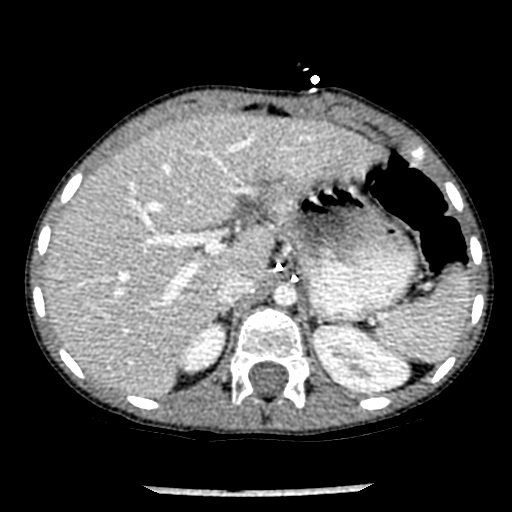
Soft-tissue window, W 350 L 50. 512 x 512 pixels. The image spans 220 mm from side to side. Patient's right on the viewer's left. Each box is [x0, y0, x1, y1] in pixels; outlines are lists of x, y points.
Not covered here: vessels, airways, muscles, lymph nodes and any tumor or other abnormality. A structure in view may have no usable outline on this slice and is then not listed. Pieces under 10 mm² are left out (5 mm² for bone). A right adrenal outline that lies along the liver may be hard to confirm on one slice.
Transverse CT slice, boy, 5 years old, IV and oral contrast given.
Anatomy:
Spinal canal: [251, 363, 286, 395]
Liver: outline 211,114 294,118 336,126 382,146 386,157 362,167 338,171 312,184 303,191 294,216 285,223 273,221 270,205 257,196 245,197 232,207 227,214 230,245 236,234 251,224 261,223 274,229 273,249 261,273 243,295 217,312 189,341 177,359 174,380 167,391 151,395 119,389 102,381 80,363 50,315 45,280 56,224 90,177 119,151 164,125
Spleen: outline 456,268 463,270 469,277 469,300 459,336 445,359 430,361 417,358 400,353 378,340 379,322 386,313 398,306 429,298 439,289 447,272
Stomach: outline 340,179 352,180 377,200 404,228 419,252 419,264 408,296 363,320 334,320 317,315 309,305 296,260 283,241 283,235 297,218 306,194 322,184
Large intestine: outline 389,145 439,183 469,246 468,268 459,264 448,265 432,292 409,303 407,301 422,265 418,241 412,231 357,177 359,170 386,160
Right adrenal gland: [220, 309, 231, 318]
Right kidney: [181, 327, 224, 373]
Left kidney: outline 323,327 352,327 360,330 405,361 408,368 407,378 392,389 378,392 362,391 342,385 326,370 316,352 315,335
Skeleton: [33, 287, 44, 316]; [38, 226, 50, 254]; [60, 349, 83, 377]; [61, 174, 81, 202]; [128, 396, 157, 409]; outline 266,309 281,312 297,327 301,356 308,365 308,374 302,382 304,402 301,407 283,393 289,381 287,368 271,359 255,362 249,368 247,375 252,388 251,393 239,404 232,401 233,375 230,367 237,352 242,326 251,315; [360, 397, 389, 410]; [431, 357, 454, 382]; [446, 182, 462, 210]; [470, 237, 482, 263]; [471, 295, 483, 323]
Outer skin contour: outline 210,84 281,89 296,94 320,92 329,85 348,90 409,122 452,168 473,203 485,235 493,271 493,300 489,321 476,352 458,376 436,396 391,419 326,434 185,432 142,425 97,407 77,393 49,363 28,318 24,278 30,239 52,191 72,164 124,116 168,92